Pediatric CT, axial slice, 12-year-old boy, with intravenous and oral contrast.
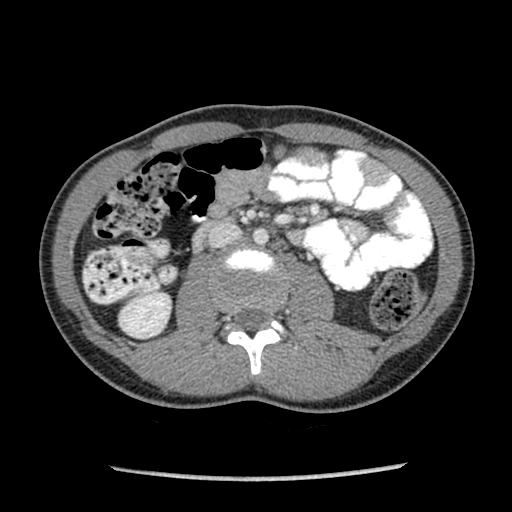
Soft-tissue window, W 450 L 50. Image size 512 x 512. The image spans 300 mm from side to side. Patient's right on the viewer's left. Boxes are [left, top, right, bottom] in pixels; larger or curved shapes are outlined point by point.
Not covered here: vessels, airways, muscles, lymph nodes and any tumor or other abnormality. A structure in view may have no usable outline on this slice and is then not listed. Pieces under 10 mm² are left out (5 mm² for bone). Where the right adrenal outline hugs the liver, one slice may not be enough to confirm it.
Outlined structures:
Large intestine: outline 165,150 171,150 181,158 175,188 187,202 182,209 161,220 162,228 154,237 170,241 169,255 157,261 161,265 176,265 179,275 174,282 158,289 106,305 94,303 87,298 82,284 84,259 90,251 116,242 94,235 94,213 120,179 154,154; outline 391,269 412,272 416,276 424,295 424,302 421,309 403,326 393,331 386,331 375,328 371,324 369,306 375,291
Right kidney: [117, 290, 171, 340]
Small intestine: outline 244,135 261,138 268,149 278,144 290,149 297,145 329,151 356,149 379,160 395,172 423,204 434,238 430,256 413,269 391,267 377,271 364,288 352,291 327,278 316,257 307,248 295,245 284,233 286,228 303,229 341,215 311,199 286,203 251,202 234,207 223,217 210,216 194,222 188,212 188,199 176,186 184,163 182,149 with a hole 369,212 378,215 386,227 376,230 352,218
Duodenum: outline 227,216 231,216 235,220 235,222 234,223 230,221 224,221 213,226 205,238 203,250 198,253 194,253 192,251 192,236 196,229 204,221 208,219 221,220
Bones: [226, 249, 273, 271]; outline 273,321 277,322 282,328 281,331 278,329 275,330 280,338 276,342 266,344 263,347 260,356 260,371 256,374 253,374 251,372 250,359 245,348 239,344 231,344 227,340 227,337 232,331 242,331 250,339 253,339 259,331 271,328 271,323
Skin surface: outline 216,104 295,104 351,116 417,150 444,176 456,193 473,241 474,270 469,298 457,326 442,348 414,377 390,395 363,407 335,413 305,413 258,401 193,409 163,407 131,397 106,383 74,353 56,327 44,299 38,259 46,217 66,180 81,164 104,148 176,114